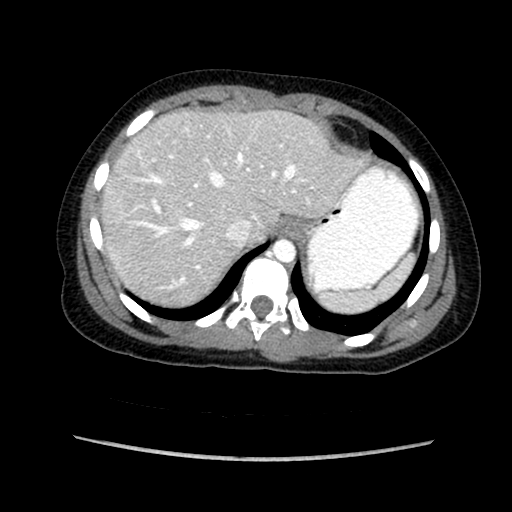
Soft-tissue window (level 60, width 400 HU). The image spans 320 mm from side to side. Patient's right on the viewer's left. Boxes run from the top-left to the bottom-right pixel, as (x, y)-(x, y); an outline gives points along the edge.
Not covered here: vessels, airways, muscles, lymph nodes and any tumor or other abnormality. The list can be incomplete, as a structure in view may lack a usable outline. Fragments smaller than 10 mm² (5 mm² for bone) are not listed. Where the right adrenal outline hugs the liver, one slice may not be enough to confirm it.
Pediatric CT, axial slice, 10-year-old girl, IV and oral contrast given.
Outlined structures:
Liver: outline (268, 109) (290, 112) (309, 120) (334, 150) (364, 158) (367, 162) (320, 216) (305, 218) (281, 211) (272, 230) (236, 254) (214, 285) (196, 301) (165, 306) (132, 292) (114, 267) (102, 225) (104, 192) (122, 151) (145, 127) (169, 114) (185, 111) (244, 113). The right lung is at outline (240, 263) (242, 265) (240, 267) (241, 270) (239, 276) (230, 291) (220, 301) (215, 302) (212, 300) (210, 298) (211, 296) (217, 290) (231, 270) (235, 266) (239, 267). Vertebral canal: outline (259, 296) (269, 298) (272, 304) (270, 311) (264, 316) (257, 315) (253, 312) (251, 308) (253, 300). The esophagus is at (280, 220)-(299, 236). Left lung at outline (296, 272) (303, 289) (308, 296) (320, 309) (328, 314) (339, 317) (361, 316) (386, 304) (389, 304) (388, 311) (374, 325) (359, 333) (345, 333) (335, 329) (316, 326) (311, 323) (302, 312) (299, 297) (294, 290) (292, 282) (293, 276); outline (376, 139) (381, 139) (388, 143) (400, 156) (402, 164) (396, 163) (380, 155) (374, 149) (373, 146) (373, 143); outline (422, 257) (423, 261) (421, 270) (410, 290) (398, 303) (391, 303) (410, 280). The stomach is at outline (370, 166) (392, 170) (407, 182) (418, 209) (414, 239) (404, 256) (374, 285) (355, 290) (315, 292) (306, 273) (308, 229) (332, 209) (353, 179). The spleen is at outline (410, 253) (414, 255) (414, 261) (401, 285) (389, 297) (369, 309) (356, 313) (341, 313) (328, 309) (320, 302) (318, 296) (321, 293) (347, 293) (374, 288). Heart: outline (330, 122) (341, 122) (351, 127) (355, 132) (357, 138) (356, 144) (353, 147) (348, 148) (342, 147) (332, 141) (326, 132) (326, 126). Bone: outline (92, 218) (95, 218) (100, 226) (102, 234) (102, 245) (100, 249) (95, 246) (90, 235) (89, 226); outline (103, 163) (107, 163) (108, 165) (108, 177) (106, 182) (98, 190) (94, 186) (94, 177) (96, 170); outline (120, 294) (127, 296) (140, 306) (147, 313) (150, 321) (144, 320) (132, 312) (121, 300); outline (149, 110) (151, 110) (153, 114) (147, 123) (135, 133) (128, 135) (126, 132) (130, 124) (139, 115); outline (221, 308) (224, 309) (221, 316) (217, 321) (211, 325) (207, 327) (201, 327) (196, 324) (198, 320); outline (259, 258) (282, 265) (287, 275) (285, 291) (287, 302) (293, 298) (297, 300) (301, 315) (308, 326) (307, 329) (301, 330) (294, 324) (287, 304) (284, 308) (286, 318) (283, 321) (278, 320) (272, 323) (258, 340) (254, 336) (251, 321) (248, 318) (242, 317) (233, 328) (226, 324) (226, 320) (242, 301) (241, 293) (245, 272) (248, 266) with a hole (259, 294) (269, 296) (274, 302) (273, 309) (267, 315) (264, 323) (258, 323) (254, 320) (254, 315) (249, 307) (252, 299); (234, 294)-(237, 300); (284, 328)-(290, 335); outline (362, 334) (371, 334) (373, 337) (370, 341) (363, 345) (348, 346) (345, 344) (344, 342) (348, 338); outline (425, 274) (427, 274) (428, 276) (426, 286) (419, 297) (410, 306) (408, 306) (407, 300) (410, 294) (419, 280); outline (410, 160) (414, 161) (425, 173) (429, 183) (429, 189) (427, 191) (423, 188) (417, 179) (410, 165); outline (434, 220) (438, 223) (440, 235) (437, 249) (433, 252) (430, 250) (430, 226). The body surface (skin) is at outline (207, 68) (308, 76) (350, 84) (383, 98) (411, 120) (450, 173) (475, 235) (481, 269) (480, 294) (473, 319) (460, 337) (435, 353) (388, 373) (288, 373) (266, 369) (191, 367) (139, 359) (95, 344) (70, 323) (61, 303) (62, 267) (56, 244) (56, 227) (64, 192) (78, 162) (107, 122) (141, 89) (166, 76).